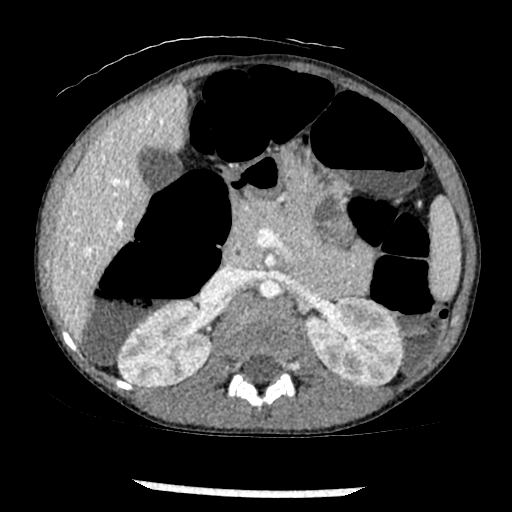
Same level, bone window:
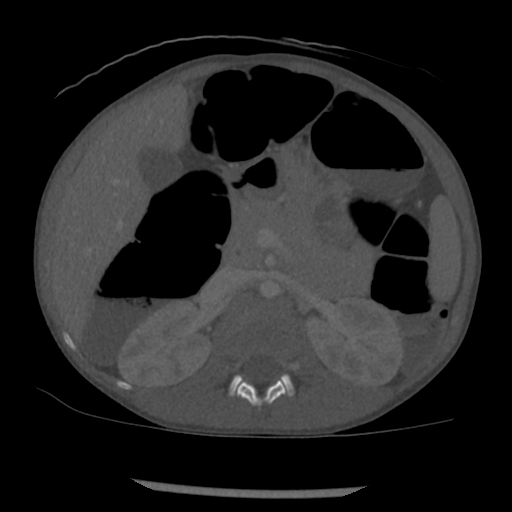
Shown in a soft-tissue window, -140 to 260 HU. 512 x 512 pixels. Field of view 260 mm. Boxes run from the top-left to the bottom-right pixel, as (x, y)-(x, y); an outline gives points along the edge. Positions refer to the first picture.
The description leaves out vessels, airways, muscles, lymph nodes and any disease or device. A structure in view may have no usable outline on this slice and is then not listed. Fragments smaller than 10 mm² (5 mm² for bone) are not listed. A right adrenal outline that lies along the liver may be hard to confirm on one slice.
Axial CT, 8 y, male, IV contrast given.
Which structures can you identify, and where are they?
Liver: outline (179, 84) (184, 86) (186, 96) (182, 146) (175, 151) (144, 144) (136, 150) (135, 171) (149, 196) (130, 234) (95, 279) (78, 337) (75, 338) (58, 307) (52, 283) (56, 221) (68, 183) (87, 148) (108, 125) (147, 98); 37.0 cm²
Large intestine: outline (193, 168) (215, 172) (230, 191) (231, 229) (223, 245) (219, 268) (199, 293) (166, 303) (133, 327) (121, 342) (113, 363) (103, 365) (93, 361) (82, 348) (82, 335) (90, 298) (98, 280) (131, 238) (151, 196); outline (262, 62) (317, 74) (338, 87) (351, 88) (369, 96) (404, 123) (423, 153) (425, 170) (422, 179) (394, 201) (415, 214) (427, 229) (429, 288) (436, 300) (449, 302) (450, 315) (439, 347) (424, 365) (413, 372) (404, 373) (401, 367) (404, 341) (395, 319) (369, 294) (377, 250) (356, 233) (348, 220) (346, 201) (354, 191) (312, 157) (299, 139) (271, 147) (240, 163) (202, 157) (186, 144) (192, 102) (205, 78) (224, 68); 114.9 cm²
Right kidney: outline (183, 300) (192, 301) (197, 307) (188, 331) (203, 334) (211, 344) (204, 363) (189, 376) (168, 385) (146, 386) (125, 380) (118, 368) (118, 356) (128, 336) (160, 309); 14.3 cm²
Gallbladder: (136, 146)-(181, 190); 3.9 cm²
Duodenum: outline (217, 164) (228, 168) (237, 176) (237, 178) (244, 188) (242, 192) (235, 193) (231, 189) (228, 181) (214, 169) (214, 165); (223, 244)-(247, 265); 2.1 cm²
Pancreas: outline (240, 197) (270, 203) (309, 228) (328, 248) (347, 251) (358, 240) (371, 247) (375, 253) (365, 291) (360, 295) (347, 294) (335, 299) (323, 297) (298, 276) (278, 237) (267, 227) (256, 234) (257, 250) (253, 253) (233, 243) (233, 203); 16.9 cm²
Stomach: (238, 153)-(281, 197); (329, 232)-(347, 248); 4.3 cm²
Spinal canal: (244, 355)-(278, 382)
Small intestine: outline (294, 143) (300, 144) (305, 152) (341, 185) (343, 213) (355, 235) (351, 242) (342, 231) (331, 232) (324, 241) (310, 226) (288, 212) (280, 153) (287, 145); 10.7 cm²
Left kidney: outline (350, 297) (376, 304) (391, 317) (397, 328) (402, 348) (401, 360) (394, 375) (382, 384) (357, 383) (331, 370) (318, 355) (308, 334) (306, 322) (309, 317) (315, 316) (326, 323) (334, 304); 15.7 cm²
Spleen: outline (439, 195) (446, 197) (453, 209) (460, 248) (460, 270) (457, 286) (454, 293) (445, 300) (439, 300) (435, 297) (431, 285) (430, 210) (434, 199); 6.9 cm²
Bones: (63, 332)-(75, 349); (116, 381)-(131, 389); outline (283, 374) (287, 374) (289, 376) (293, 387) (293, 394) (290, 396) (286, 393) (280, 395) (271, 403) (263, 401) (260, 405) (253, 405) (245, 398) (242, 398) (235, 394) (232, 396) (229, 394) (230, 384) (234, 376) (240, 375) (244, 381) (253, 386) (256, 391) (256, 395) (262, 399) (266, 395) (267, 389) (274, 384)
Skin surface: outline (284, 53) (316, 58) (358, 76) (411, 110) (448, 148) (467, 184) (479, 233) (479, 278) (469, 322) (456, 350) (432, 379) (389, 411) (357, 427) (314, 437) (203, 435) (167, 429) (132, 412) (91, 383) (69, 361) (54, 338) (39, 302) (34, 273) (36, 223) (42, 196) (57, 162) (84, 127) (110, 104) (150, 79) (185, 62) (209, 56) (264, 57)